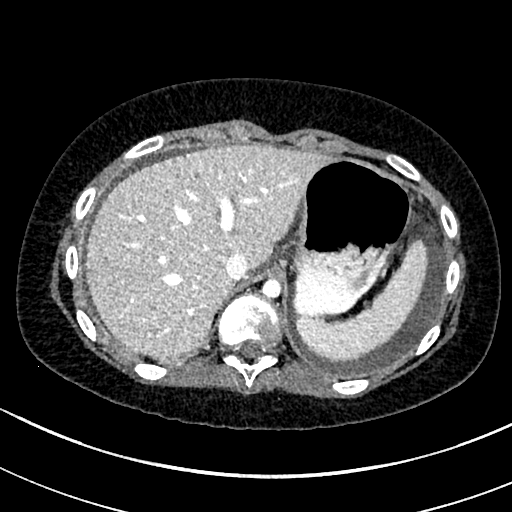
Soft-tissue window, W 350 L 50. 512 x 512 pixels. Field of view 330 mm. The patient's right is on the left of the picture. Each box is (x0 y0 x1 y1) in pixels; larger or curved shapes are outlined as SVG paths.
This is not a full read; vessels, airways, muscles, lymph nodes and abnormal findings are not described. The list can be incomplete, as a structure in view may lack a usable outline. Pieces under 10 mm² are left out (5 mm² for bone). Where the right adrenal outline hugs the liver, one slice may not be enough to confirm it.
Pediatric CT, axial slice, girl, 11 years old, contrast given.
Structures:
[{"structure": "liver", "location": ["outline M238 145L306 152L336 159L320 164L305 178L289 231L283 240L273 245L271 256L266 261L247 270L244 255L235 254L227 259L225 270L234 283L213 316L206 344L177 367L152 360L123 344L106 326L92 301L86 283L85 262L94 220L112 191L139 170L177 156Z"]},
{"structure": "spinal canal", "location": ["outline M250 340L258 343L259 352L256 357L252 359H246L240 352L241 346L244 342Z"]},
{"structure": "stomach", "location": ["outline M336 160L358 162L404 186L411 196L410 217L399 246L378 282L350 311L340 316H301L290 307L289 268L296 214L308 177L317 168Z"]},
{"structure": "spleen", "location": ["outline M418 239L423 242L427 255L425 281L397 332L379 348L353 359L330 361L311 352L298 334L297 320L317 318L327 322L340 321L366 310L372 299L386 288L406 253Z"]},
{"structure": "skeleton", "location": ["outline M70 247H73L77 253V271L73 277H71L66 270V252Z", "outline M91 188L95 191L93 201L86 213L81 218H78L76 215V204L81 195Z", "outline M79 311L83 312L91 321L95 329V337L93 339L90 338L80 326L77 319V313Z", "outline M156 137H160L162 140L161 145L158 148L136 157L127 156L128 152L139 143Z", "outline M139 364H150L158 366L163 368L165 372L162 376L156 379H147L141 376L136 371V367Z", "outline M243 296H254L268 304L275 313L276 319L272 321L266 312H262L256 323L251 321L248 323L257 334L258 337L256 339L248 338L238 343H227L222 339L220 333V320L227 307L232 302Z", "outline M229 356H233L241 363L248 365H253L257 363L264 356H270L274 358L275 362L272 365L261 370L254 377L251 384L247 385L244 375L225 361V359Z", "outline M351 380H364L367 384L362 390L356 393H341L334 387L336 383Z", "outline M388 154H392L410 164L417 172L419 176L418 178L415 179L409 177L399 171L385 158Z", "outline M434 327H437L439 330L437 337L428 348L419 353L418 347L422 339Z", "outline M443 207L447 208L455 219L457 230L453 236H450L444 228L440 214L441 209Z", "outline M453 262L456 263L459 268V278L454 289L452 291H449L446 286V276L448 269Z"]},
{"structure": "outer skin contour", "location": ["outline M215 78H275L367 94L420 120L460 156L475 178L489 209L501 269L499 311L491 344L480 364L463 382L427 403L372 421L310 431L237 430L183 423L116 405L59 376L32 353L18 324L16 278L28 220L52 168L85 128L115 106L165 86Z"]}]